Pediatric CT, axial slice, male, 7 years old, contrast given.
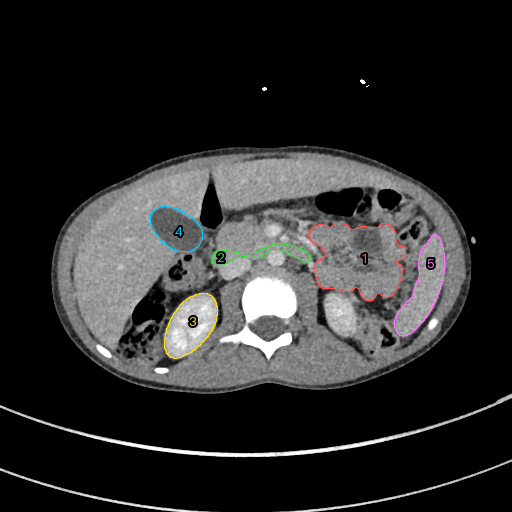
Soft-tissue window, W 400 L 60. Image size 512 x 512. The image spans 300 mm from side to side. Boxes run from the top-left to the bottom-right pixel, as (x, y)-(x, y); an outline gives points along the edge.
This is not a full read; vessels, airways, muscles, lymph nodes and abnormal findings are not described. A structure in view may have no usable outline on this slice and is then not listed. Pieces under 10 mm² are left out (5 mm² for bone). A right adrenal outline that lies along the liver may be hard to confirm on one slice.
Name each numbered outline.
1: small intestine
2: duodenum
3: right kidney
4: gallbladder
5: spleen
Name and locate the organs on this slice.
| Label | Position |
|---|---|
| Liver | outline (201, 168) (208, 170) (208, 176) (196, 216) (167, 204) (150, 210) (147, 219) (152, 233) (174, 255) (131, 310) (115, 347) (106, 346) (88, 327) (76, 296) (75, 263) (85, 235) (100, 216) (133, 190) (161, 178); outline (276, 158) (348, 166) (385, 178) (401, 189) (349, 185) (238, 208) (228, 208) (222, 203) (212, 174) (214, 167) |
| Large intestine | outline (188, 252) (201, 260) (205, 279) (195, 287) (167, 293) (166, 315) (160, 334) (164, 352) (162, 358) (151, 365) (130, 363) (122, 359) (117, 354) (116, 347) (130, 322) (133, 310) (171, 262) (179, 254); (199, 176)-(223, 230); (278, 198)-(307, 208); outline (355, 186) (361, 186) (370, 193) (376, 188) (397, 190) (415, 203) (416, 214) (423, 217) (427, 223) (427, 236) (418, 251) (411, 284) (403, 301) (401, 289) (408, 246) (400, 243) (397, 235) (400, 229) (410, 223) (410, 219) (398, 224) (384, 220) (367, 221) (319, 213) (312, 206) (312, 198) (315, 194); (356, 315)-(399, 355) |
| Gallbladder | (150, 206)-(202, 251) |
| Right kidney | (164, 293)-(217, 358) |
| Duodenum | (212, 250)-(247, 265); outline (277, 243) (288, 244) (300, 248) (309, 254) (310, 259) (306, 262) (285, 251) (278, 249) (271, 249) (260, 257) (254, 256) (258, 250) (271, 244) |
| Pancreas | (216, 222)-(274, 254) |
| Spinal canal | (255, 317)-(282, 339) |
| Small intestine | outline (335, 223) (344, 223) (351, 229) (360, 226) (377, 227) (381, 223) (393, 228) (396, 242) (405, 247) (405, 254) (396, 261) (401, 265) (402, 273) (390, 296) (383, 297) (377, 293) (372, 300) (365, 300) (356, 287) (342, 291) (322, 288) (318, 284) (314, 265) (325, 253) (310, 240) (308, 232) (318, 224) (330, 227) |
| Left kidney | (324, 292)-(357, 336) |
| Spleen | outline (433, 234) (440, 238) (443, 247) (443, 280) (435, 302) (427, 316) (411, 333) (402, 336) (397, 333) (394, 327) (394, 320) (398, 311) (412, 296) (419, 276) (418, 259) (420, 252) |
| Bones | (96, 345)-(110, 357); (155, 368)-(167, 373); outline (245, 326) (247, 326) (251, 332) (264, 341) (268, 342) (274, 340) (284, 333) (289, 333) (291, 335) (291, 341) (287, 345) (276, 348) (268, 358) (263, 351) (258, 347) (245, 344) (241, 341) (234, 342) (220, 340) (226, 336) (235, 335) (239, 333); (242, 278)-(296, 322); (428, 319)-(437, 328) |
| Skin surface | outline (295, 145) (338, 148) (382, 162) (429, 187) (455, 213) (471, 243) (469, 289) (457, 318) (432, 347) (401, 367) (346, 387) (302, 389) (265, 383) (221, 393) (175, 392) (138, 385) (107, 371) (80, 350) (58, 317) (51, 288) (54, 245) (63, 224) (77, 207) (100, 190) (176, 156) (234, 146) (273, 148) |